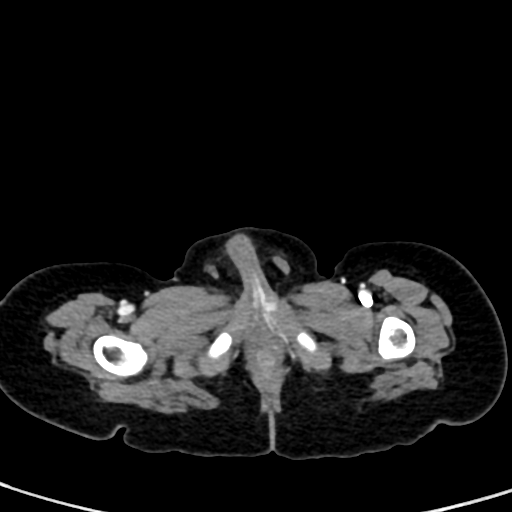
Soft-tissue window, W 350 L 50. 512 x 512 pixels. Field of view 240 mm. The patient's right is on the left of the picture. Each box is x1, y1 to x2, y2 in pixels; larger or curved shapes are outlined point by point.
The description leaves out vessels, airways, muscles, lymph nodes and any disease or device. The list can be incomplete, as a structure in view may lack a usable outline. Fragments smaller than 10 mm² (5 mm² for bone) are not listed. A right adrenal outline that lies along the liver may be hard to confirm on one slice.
CT, axial slice, 3-year-old male, contrast given.
Outlined structures:
| Structure | Location |
|---|---|
| Upper right femur | x1=94 y1=336 x2=146 y2=374; area 3.4 cm² |
| Rectum | x1=256 y1=344 x2=274 y2=371 |
| Upper left femur | x1=379 y1=317 x2=414 y2=358; area 2.6 cm² |
| Remaining bones | x1=209 y1=333 x2=231 y2=357; x1=298 y1=333 x2=315 y2=350 |
| Body surface (skin) | outline [245, 227, 290, 234, 306, 244, 326, 266, 356, 246, 380, 241, 427, 244, 455, 258, 487, 295, 510, 346, 510, 375, 494, 404, 469, 423, 437, 429, 413, 443, 386, 451, 350, 458, 290, 460, 272, 456, 230, 458, 149, 453, 121, 441, 90, 439, 70, 433, 30, 415, 1, 395, 0, 299, 2, 293, 21, 279, 48, 266, 72, 262, 116, 262, 164, 275, 171, 272, 200, 240] |